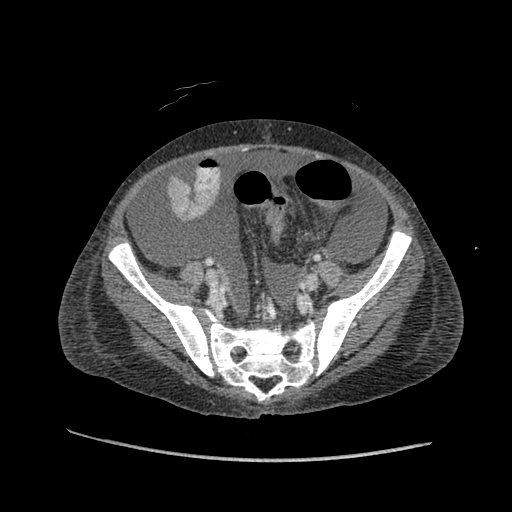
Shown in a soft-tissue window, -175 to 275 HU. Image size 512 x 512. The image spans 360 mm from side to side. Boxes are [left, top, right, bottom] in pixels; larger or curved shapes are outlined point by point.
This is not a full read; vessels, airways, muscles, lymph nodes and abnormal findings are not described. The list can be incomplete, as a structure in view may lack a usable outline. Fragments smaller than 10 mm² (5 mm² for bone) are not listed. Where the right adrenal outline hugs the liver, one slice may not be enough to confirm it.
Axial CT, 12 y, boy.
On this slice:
Small intestine: [166, 159, 221, 220]. Large intestine: outline 249,169 258,169 265,173 271,180 273,188 287,195 290,200 291,211 285,213 281,239 277,247 270,242 269,226 265,223 265,209 263,207 246,207 240,204 232,193 232,184 235,178; [293, 158, 353, 209]. The bones are at outline 122,243 128,244 145,280 161,298 173,304 187,305 192,308 191,311 197,318 206,337 208,349 206,355 212,365 213,375 206,374 198,367 187,353 165,314 136,288 109,258 110,252; outline 206,310 225,328 275,331 286,337 280,353 291,364 300,360 303,349 294,335 312,322 315,340 313,357 308,361 312,365 312,372 302,384 286,385 280,393 261,400 244,386 228,382 218,371 212,355 209,329 214,322 with a hole 235,345 243,346 249,354 238,364 229,356 229,351 with a hole 252,374 260,377 279,374 283,379 266,395 247,379; outline 396,231 411,238 398,266 384,285 358,310 339,349 326,367 316,375 319,365 317,339 328,307 336,301 356,294 364,287 377,271. Skin surface at outline 247,119 289,120 334,132 376,159 407,191 441,250 461,299 461,338 452,358 441,369 404,389 356,405 291,415 241,418 183,409 86,373 68,360 58,329 62,294 79,255 119,186 147,157 179,136 208,124.